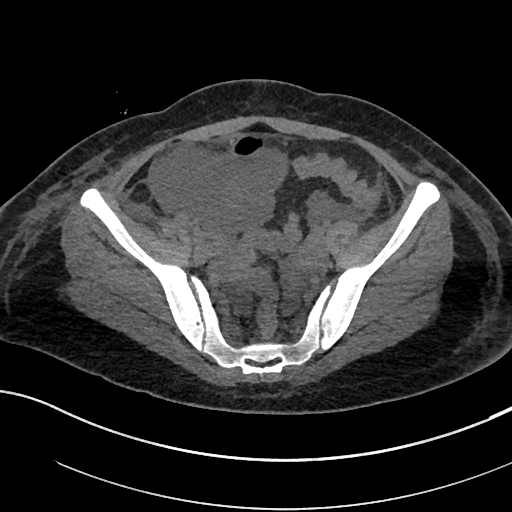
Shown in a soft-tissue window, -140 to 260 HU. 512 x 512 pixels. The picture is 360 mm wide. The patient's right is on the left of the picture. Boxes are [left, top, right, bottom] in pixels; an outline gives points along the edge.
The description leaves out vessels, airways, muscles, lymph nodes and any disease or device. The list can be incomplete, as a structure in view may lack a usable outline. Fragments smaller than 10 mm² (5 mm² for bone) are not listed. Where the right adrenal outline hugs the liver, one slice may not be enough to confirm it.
Transverse CT slice, female aged 15.
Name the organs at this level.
Small intestine, large intestine and rectum.
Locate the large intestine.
Outline 288,208 300,218 299,224 302,235 298,244 288,252 272,251 260,255 255,260 245,284 235,283 233,281 231,261 231,254 235,245 245,233 253,229 281,231 286,222; outline 322,151 331,157 343,159 357,170 360,178 366,179 376,186 377,202 373,207 362,210 356,208 353,201 346,197 337,184 330,178 310,177 300,179 293,167 294,160 303,155; about 23.0 cm² on this slice.
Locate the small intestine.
Outline 181,211 191,213 205,230 215,231 219,233 220,251 219,255 216,258 197,267 188,266 187,264 193,254 193,242 187,230 175,219 175,216; [229, 135, 274, 159]; about 10.7 cm² on this slice.
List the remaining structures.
- Rectum: [247, 267, 279, 340]; about 7.3 cm² on this slice
- Skeleton: outline 93,188 144,252 156,262 177,266 185,273 203,324 200,350 182,333 175,322 164,288 157,276 115,238 92,210 80,202 83,194; outline 192,277 197,278 205,288 221,336 229,346 235,349 253,345 295,345 302,338 310,313 321,293 329,286 329,293 323,303 317,324 318,346 301,363 288,363 278,372 244,373 239,365 232,367 221,365 211,354 204,351 207,342 206,323 with a hole 276,357 281,359 273,366 257,367 245,362 247,358 265,362; outline 423,182 432,184 437,189 439,197 422,212 406,238 367,279 345,331 324,349 321,344 325,325 322,322 322,316 339,277 350,268 369,264 385,247 406,212 417,187
- Outer skin contour: outline 246,78 278,80 316,92 352,96 380,106 440,144 487,187 511,216 511,350 508,353 462,379 404,399 336,413 259,415 200,409 153,397 115,385 35,349 0,340 1,203 91,134 128,116 161,110 206,86